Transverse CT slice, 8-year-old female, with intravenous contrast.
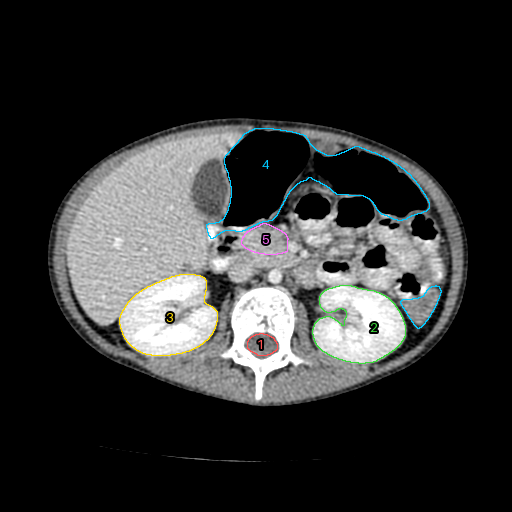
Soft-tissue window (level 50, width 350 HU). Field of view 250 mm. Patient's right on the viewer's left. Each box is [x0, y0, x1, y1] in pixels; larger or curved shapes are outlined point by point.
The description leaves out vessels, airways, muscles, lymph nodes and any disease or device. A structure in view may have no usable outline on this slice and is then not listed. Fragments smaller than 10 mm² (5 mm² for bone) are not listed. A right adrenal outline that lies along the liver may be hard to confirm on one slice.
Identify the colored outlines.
1: vertebral canal
2: left kidney
3: right kidney
4: large bowel
5: pancreas
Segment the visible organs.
| Organ or tissue | Where |
|---|---|
| Liver | outline 219,134 237,136 222,153 206,157 197,165 187,190 189,202 205,231 207,258 204,266 199,270 172,273 140,287 126,299 111,323 97,323 78,300 68,267 68,239 79,209 110,172 133,156 165,142 |
| Right kidney | outline 179,274 195,274 205,278 204,301 217,311 212,334 199,346 182,353 151,355 136,350 122,334 119,324 122,310 142,289 |
| Gallbladder | [190, 157, 228, 219] |
| Large bowel | outline 254,128 303,134 317,150 327,155 359,146 384,156 411,175 425,194 429,208 406,219 393,219 381,214 368,198 336,194 309,177 289,192 272,220 242,231 225,230 210,238 206,224 221,220 230,202 231,187 224,157 244,133; outline 435,285 439,286 441,290 437,303 425,323 421,327 417,328 407,315 400,301 402,299 420,297 429,287 |
| Duodenum | outline 224,233 241,234 238,241 239,246 252,254 264,256 294,254 304,261 312,260 314,262 313,277 315,285 310,288 298,285 284,267 257,266 243,260 234,263 225,271 212,271 209,265 210,249 217,238 |
| Pancreas | [241, 223, 288, 254] |
| Vertebral canal | [247, 333, 277, 355] |
| Small bowel | outline 309,191 324,192 332,198 364,198 378,215 396,222 405,222 423,214 431,217 441,231 440,255 445,264 443,282 431,283 419,295 398,298 360,283 320,284 316,274 317,258 294,231 290,219 294,201 |
| Left kidney | outline 339,285 374,290 395,304 405,324 405,336 394,350 376,361 358,363 333,357 316,345 312,329 319,318 330,316 344,324 346,312 343,309 326,312 319,304 319,296 324,290 |
| Bone | outline 263,287 278,289 286,293 289,298 294,313 289,347 301,361 294,363 289,360 285,365 269,371 263,380 261,397 257,399 254,371 249,366 237,363 232,357 225,357 222,354 228,351 234,342 232,312 236,304 245,293 with a hole 266,329 276,337 279,350 267,358 258,359 243,346 243,343 251,333 |
| Body surface (skin) | outline 217,118 338,128 408,158 439,183 455,205 463,224 468,253 467,276 453,321 426,354 392,375 341,395 292,405 255,406 188,391 130,369 99,353 78,335 56,301 48,271 49,235 62,199 90,167 118,148 173,126 |